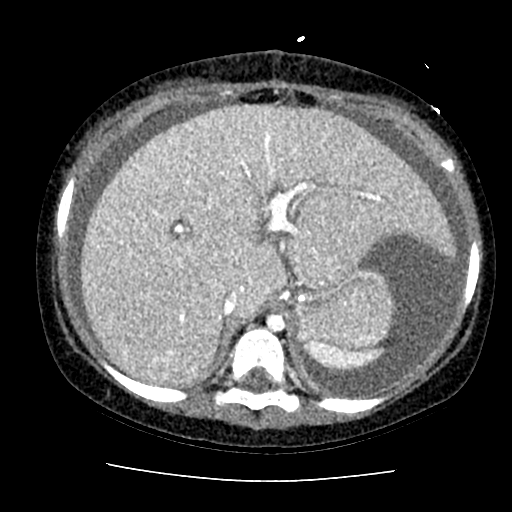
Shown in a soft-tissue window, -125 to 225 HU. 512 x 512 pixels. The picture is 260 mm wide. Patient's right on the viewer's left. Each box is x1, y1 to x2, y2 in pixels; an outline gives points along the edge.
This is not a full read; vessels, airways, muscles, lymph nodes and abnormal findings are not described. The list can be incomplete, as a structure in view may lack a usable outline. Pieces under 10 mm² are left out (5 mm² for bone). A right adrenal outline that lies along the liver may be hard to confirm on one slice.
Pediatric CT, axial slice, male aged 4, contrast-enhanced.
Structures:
Vertebral canal: x1=247 y1=371 x2=267 y2=390
Liver: outline [234, 104, 318, 108, 345, 116, 366, 129, 409, 164, 426, 183, 449, 222, 457, 255, 450, 260, 415, 238, 389, 234, 336, 281, 322, 289, 311, 289, 298, 278, 285, 254, 309, 187, 304, 181, 299, 181, 288, 188, 273, 189, 265, 197, 258, 234, 277, 250, 287, 275, 285, 287, 250, 318, 226, 321, 213, 361, 198, 380, 184, 385, 146, 383, 108, 358, 88, 324, 79, 283, 86, 223, 112, 175, 139, 147, 175, 124]; area 160.1 cm²
Spleen: x1=303 y1=341 x2=384 y2=371; area 3.9 cm²
Stomach: outline [359, 268, 378, 272, 391, 294, 393, 317, 384, 339, 367, 349, 351, 349, 318, 339, 303, 339, 298, 332, 293, 307, 295, 294, 326, 290]; area 15.6 cm²
Bone: outline [70, 181, 73, 182, 71, 201, 64, 229, 60, 235, 58, 232, 57, 225, 58, 210, 63, 193]; outline [106, 366, 140, 383, 162, 388, 174, 389, 181, 392, 185, 396, 180, 400, 169, 402, 156, 401, 146, 398, 127, 388, 114, 377]; outline [232, 388, 247, 391, 253, 394, 262, 394, 281, 390, 288, 396, 295, 396, 297, 398, 298, 405, 294, 410, 288, 411, 278, 405, 273, 404, 266, 405, 259, 409, 252, 409, 243, 403, 217, 403, 216, 397, 219, 393, 224, 394]; x1=232 y1=329 x2=283 y2=381; x1=319 y1=398 x2=379 y2=413; x1=442 y1=159 x2=453 y2=170; outline [474, 243, 476, 245, 479, 257, 478, 274, 471, 298, 468, 302, 466, 302, 465, 289, 469, 268, 469, 258, 472, 245]
Body surface (skin): outline [257, 50, 298, 52, 356, 66, 403, 86, 433, 106, 454, 130, 469, 155, 483, 189, 493, 228, 495, 283, 491, 312, 481, 351, 462, 387, 444, 402, 389, 427, 310, 447, 246, 448, 184, 439, 144, 427, 104, 409, 76, 390, 62, 374, 48, 346, 38, 304, 36, 239, 44, 194, 58, 158, 86, 118, 121, 89, 160, 70, 203, 58]